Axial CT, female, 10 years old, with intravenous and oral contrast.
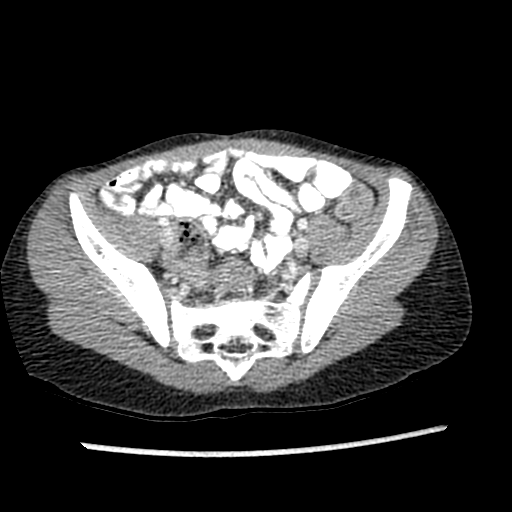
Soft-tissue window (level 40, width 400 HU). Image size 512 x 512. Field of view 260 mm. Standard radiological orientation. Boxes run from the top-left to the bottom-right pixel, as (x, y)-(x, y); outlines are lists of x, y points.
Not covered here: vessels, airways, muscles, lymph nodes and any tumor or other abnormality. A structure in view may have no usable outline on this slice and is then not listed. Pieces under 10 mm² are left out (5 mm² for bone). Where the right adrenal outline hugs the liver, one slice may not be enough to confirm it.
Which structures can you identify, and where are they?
Small intestine at outline (150, 159) (196, 159) (198, 162) (188, 173) (177, 174) (167, 171) (143, 180) (140, 190) (132, 194) (136, 208) (128, 215) (114, 213) (105, 208) (98, 200) (96, 194) (98, 189) (123, 170); outline (172, 181) (208, 198) (219, 206) (220, 211) (228, 199) (241, 205) (243, 209) (235, 218) (228, 219) (218, 215) (215, 221) (221, 225) (241, 225) (248, 216) (252, 216) (253, 227) (247, 248) (238, 254) (218, 251) (211, 243) (203, 224) (194, 217) (140, 214) (142, 202) (149, 192) (159, 185) (162, 199); outline (227, 147) (325, 159) (341, 166) (353, 177) (340, 194) (313, 212) (293, 215) (289, 235) (291, 247) (267, 274) (252, 262) (250, 249) (256, 239) (267, 233) (271, 214) (236, 187) (234, 166) (238, 158) (231, 154) (228, 156) (215, 192) (205, 191) (195, 183) (206, 169) (202, 157). The large intestine is at outline (177, 218) (189, 218) (202, 227) (211, 255) (216, 260) (235, 258) (247, 263) (253, 271) (253, 285) (237, 295) (205, 302) (174, 291) (166, 278) (164, 259) (174, 242) (173, 221); (333, 180)-(374, 222). Skeleton: outline (393, 178) (410, 186) (401, 231) (388, 250) (357, 279) (317, 343) (305, 351) (301, 338) (297, 336) (289, 352) (278, 357) (267, 355) (257, 358) (237, 379) (231, 378) (213, 359) (190, 361) (183, 358) (173, 336) (165, 345) (156, 340) (115, 284) (82, 248) (70, 210) (70, 197) (74, 194) (106, 241) (148, 270) (168, 312) (174, 300) (188, 308) (203, 309) (229, 302) (268, 300) (280, 304) (287, 300) (298, 282) (307, 277) (307, 293) (299, 307) (303, 316) (324, 270) (355, 260) (376, 235) (388, 207) (389, 183) with a hole (202, 323) (217, 326) (215, 335) (208, 340) (197, 340) (190, 335) (191, 330) with a hole (255, 323) (268, 327) (275, 337) (261, 340) (251, 330) with a hole (237, 335) (250, 344) (243, 354) (234, 355) (220, 347). The outer skin contour is at outline (256, 129) (297, 132) (385, 158) (406, 167) (421, 179) (451, 228) (467, 278) (471, 321) (460, 347) (440, 363) (398, 383) (332, 405) (225, 410) (188, 417) (148, 416) (91, 403) (35, 376) (20, 354) (1, 299) (0, 265) (1, 255) (18, 223) (39, 194) (69, 170) (108, 160) (156, 140) (186, 133) (221, 134).